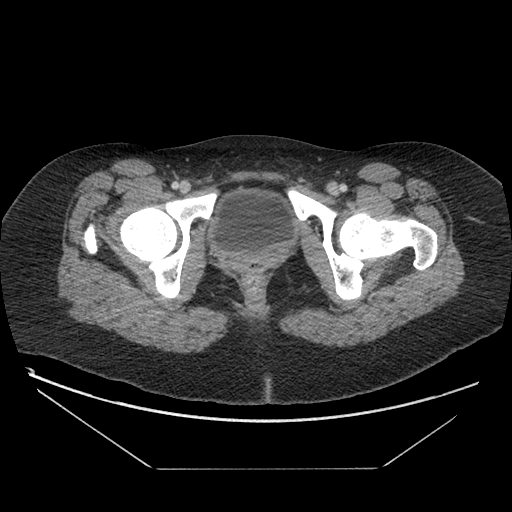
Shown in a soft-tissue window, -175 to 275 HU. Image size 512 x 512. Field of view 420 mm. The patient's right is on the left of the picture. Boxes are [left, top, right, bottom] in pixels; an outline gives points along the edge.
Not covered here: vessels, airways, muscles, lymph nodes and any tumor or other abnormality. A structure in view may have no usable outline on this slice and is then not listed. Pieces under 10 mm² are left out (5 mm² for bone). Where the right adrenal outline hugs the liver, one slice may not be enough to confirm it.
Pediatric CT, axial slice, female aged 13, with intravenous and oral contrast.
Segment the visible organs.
- Upper right femur: [85, 224, 97, 253]; [120, 208, 176, 261]
- Bladder: outline 246,187 271,190 287,199 297,219 299,231 293,248 282,252 224,256 211,252 207,234 220,198 230,190
- Uterus with cervix: [222, 254, 284, 272]
- Rectum: [240, 274, 264, 308]
- Upper left femur: outline 356,214 365,214 380,221 413,220 430,228 437,237 433,262 424,269 415,267 413,262 416,253 411,245 376,257 357,258 349,255 340,243 339,234 344,222
- Remaining bones: outline 210,193 214,193 216,197 209,217 206,219 196,216 189,225 190,243 181,268 180,289 175,297 165,297 157,290 155,274 149,268 149,265 165,255 167,257 175,253 180,248 183,237 178,222 167,214 165,205 168,202; outline 291,190 314,199 335,213 330,236 333,250 339,256 345,253 358,259 363,264 359,272 362,280 359,296 352,299 343,299 336,293 333,272 322,245 324,240 322,221 315,214 310,214 304,220 301,220 297,216 288,195
- Body surface (skin): outline 235,134 279,136 336,150 360,150 391,142 428,142 458,152 484,168 501,187 510,221 510,289 499,327 487,337 406,381 340,401 306,405 256,404 245,407 209,401 181,401 92,375 53,359 23,353 14,338 2,295 0,239 1,221 27,182 55,158 87,146 125,142 157,150